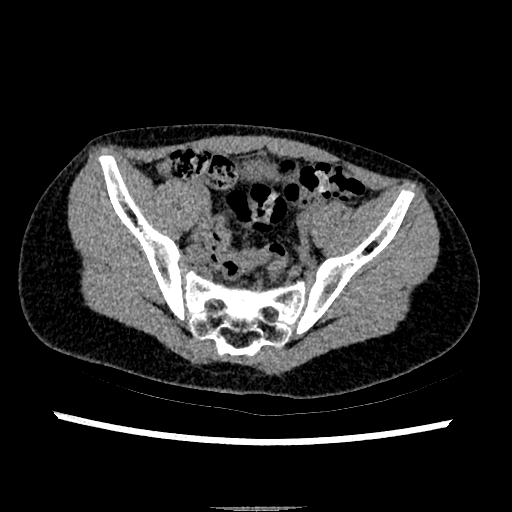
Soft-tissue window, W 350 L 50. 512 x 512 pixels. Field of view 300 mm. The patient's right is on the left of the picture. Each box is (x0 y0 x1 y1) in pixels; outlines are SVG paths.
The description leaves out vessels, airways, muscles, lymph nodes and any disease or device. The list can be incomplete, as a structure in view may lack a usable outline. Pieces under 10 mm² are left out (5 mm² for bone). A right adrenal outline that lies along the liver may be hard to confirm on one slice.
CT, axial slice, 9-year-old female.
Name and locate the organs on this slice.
[{"structure": "small intestine", "location": ["(276 158 297 181)"]},
{"structure": "large intestine", "location": ["(157 147 237 189)", "outline M314 162L342 166L362 181L364 194L347 201L315 198L306 207L292 205L284 219L268 233L252 231L230 219L228 224L234 248H259L276 240L287 250L288 259L283 271L273 280L266 264L257 265L234 280L224 279L208 262L202 235L209 220L226 206L227 193L233 189L246 190L257 182L268 184L280 193L286 182L297 179L301 166Z"]},
{"structure": "urinary bladder", "location": ["(242 160 275 178)"]},
{"structure": "skeleton", "location": ["outline M101 156H111L115 160L124 185L144 219L153 229L168 237L176 246L179 254L177 266L180 270L183 319L173 312L166 301L139 240L115 212L99 159Z", "outline M189 272L228 290L254 293L288 288L302 282L305 289L303 304L293 323L288 325L289 338L280 349L265 344L252 355L220 354L212 338L203 342L195 341L188 327V318L192 315L186 300V275Z with a hole M214 297L222 299L227 305L224 313L216 318L202 310L203 303Z with a hole M265 305L275 307L280 312L279 316L268 322L259 311Z with a hole M223 325L239 333L251 328L258 332L259 342L255 341L246 348H233L220 336L219 329Z", "outline M402 190L412 192L413 196L394 236L382 250L354 272L313 324L305 331L298 333V324L308 305L309 294L320 266L329 258L344 256L361 244L381 223Z"]},
{"structure": "outer skin contour", "location": ["outline M178 124H250L312 132L375 150L421 173L443 195L460 221L477 263L479 300L465 333L445 353L399 377L357 391L316 399L257 393L223 394L178 387L80 361L45 345L26 321L18 292L22 239L39 198L93 139L118 130Z"]}]